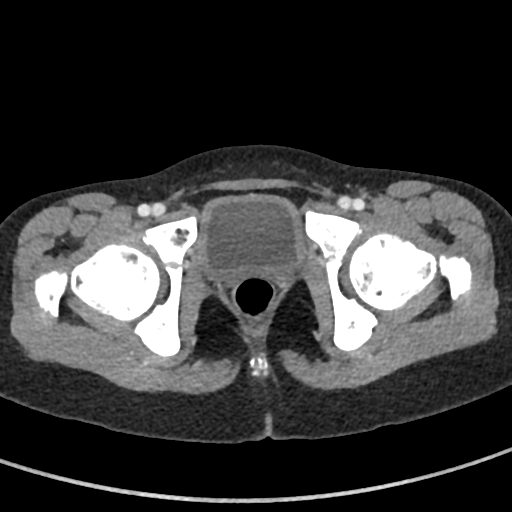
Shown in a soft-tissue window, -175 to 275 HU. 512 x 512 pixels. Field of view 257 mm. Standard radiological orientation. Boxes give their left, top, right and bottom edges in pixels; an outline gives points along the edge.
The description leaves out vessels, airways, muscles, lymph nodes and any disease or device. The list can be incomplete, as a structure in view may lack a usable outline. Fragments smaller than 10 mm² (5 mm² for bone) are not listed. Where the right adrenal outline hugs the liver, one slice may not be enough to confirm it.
CT, axial slice, girl aged 9, contrast given.
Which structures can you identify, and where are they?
Right proximal femur at left=35, top=269, right=67, bottom=317; outline (112, 244) (130, 246) (143, 252) (153, 260) (158, 270) (159, 283) (155, 297) (149, 307) (134, 318) (119, 319) (102, 313) (81, 300) (71, 287) (73, 268) (89, 259) (103, 246). Urinary bladder at outline (240, 194) (281, 196) (293, 203) (303, 232) (304, 260) (301, 265) (289, 271) (234, 277) (217, 276) (202, 267) (198, 238) (204, 204) (210, 198). Rectum: left=232, top=276, right=276, bottom=322. Left proximal femur: outline (382, 233) (410, 241) (432, 255) (436, 261) (435, 274) (430, 281) (406, 302) (391, 310) (378, 309) (364, 302) (355, 291) (349, 276) (350, 261) (356, 249) (371, 237); left=439, top=254, right=471, bottom=300. Other bones: outline (189, 217) (195, 219) (196, 237) (186, 250) (181, 262) (181, 285) (177, 308) (179, 348) (172, 355) (162, 356) (152, 351) (135, 331) (137, 325) (155, 307) (163, 304) (170, 295) (170, 277) (166, 265) (154, 247) (144, 240) (144, 236) (151, 228); outline (310, 211) (345, 218) (355, 222) (360, 229) (341, 258) (337, 271) (337, 284) (342, 295) (356, 301) (370, 312) (375, 317) (376, 323) (369, 337) (352, 350) (341, 349) (334, 342) (334, 308) (326, 270) (328, 259) (306, 232) (306, 214). The skin surface is at outline (253, 144) (297, 148) (355, 166) (452, 178) (479, 188) (509, 209) (510, 388) (438, 415) (358, 435) (334, 439) (256, 441) (230, 446) (185, 445) (131, 437) (46, 415) (1, 399) (1, 218) (42, 194) (95, 182) (144, 176) (201, 152).